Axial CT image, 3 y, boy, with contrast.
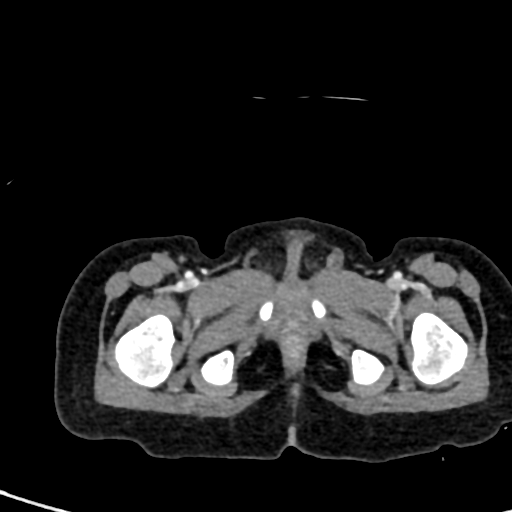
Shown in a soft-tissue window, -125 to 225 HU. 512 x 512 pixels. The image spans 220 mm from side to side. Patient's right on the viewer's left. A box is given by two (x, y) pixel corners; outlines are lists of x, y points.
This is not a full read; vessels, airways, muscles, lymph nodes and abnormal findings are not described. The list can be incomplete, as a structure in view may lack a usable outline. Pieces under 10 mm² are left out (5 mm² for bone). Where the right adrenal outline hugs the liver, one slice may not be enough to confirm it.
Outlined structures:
- Right proximal femur: outline (156, 315) (165, 316) (171, 323) (174, 341) (169, 355) (172, 365) (168, 375) (161, 382) (153, 386) (146, 386) (121, 370) (117, 362) (116, 346) (123, 335)
- Left proximal femur: outline (424, 313) (432, 314) (445, 323) (463, 340) (467, 350) (461, 368) (433, 384) (420, 380) (413, 370) (414, 346) (411, 334) (416, 318)
- Other bones: (202, 351)-(233, 384); (260, 303)-(271, 319); (313, 302)-(324, 316); (352, 350)-(382, 383)
- Skin surface: outline (285, 218) (308, 218) (339, 226) (376, 251) (387, 250) (412, 237) (452, 238) (475, 247) (509, 275) (510, 428) (471, 446) (447, 448) (389, 462) (363, 463) (323, 459) (298, 452) (263, 460) (163, 459) (129, 443) (80, 437) (65, 427) (54, 400) (57, 325) (70, 288) (96, 255) (125, 240) (154, 236) (183, 236) (213, 249) (244, 226)